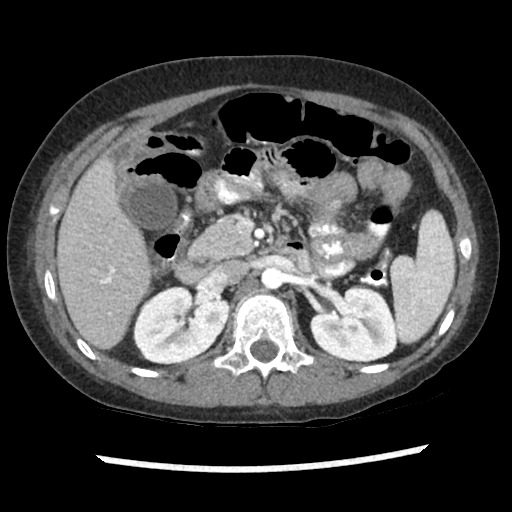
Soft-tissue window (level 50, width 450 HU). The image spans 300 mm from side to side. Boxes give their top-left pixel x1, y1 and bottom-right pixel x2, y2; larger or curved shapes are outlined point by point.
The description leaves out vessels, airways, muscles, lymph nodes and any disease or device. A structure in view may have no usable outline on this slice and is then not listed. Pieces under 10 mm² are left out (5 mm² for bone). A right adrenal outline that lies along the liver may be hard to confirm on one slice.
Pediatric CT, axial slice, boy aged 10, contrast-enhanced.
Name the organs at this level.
Spinal canal, liver, gallbladder, spleen, pancreas, duodenum, small intestine, large intestine, right kidney and left kidney.
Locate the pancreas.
At x1=186 y1=213 x2=255 y2=260; 7.6 cm².
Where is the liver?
Outline [99, 157, 108, 157, 113, 163, 115, 203, 141, 232, 150, 268, 149, 285, 133, 311, 127, 332, 120, 342, 106, 350, 91, 345, 72, 323, 62, 295, 56, 262, 58, 233, 72, 193]; 41.6 cm².
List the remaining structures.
- Spinal canal: x1=250 y1=338 x2=279 y2=362
- Gallbladder: x1=124 y1=180 x2=177 y2=229; 7.5 cm²
- Spleen: outline [430, 208, 443, 215, 449, 230, 455, 253, 453, 284, 436, 321, 414, 342, 401, 343, 396, 329, 390, 265, 400, 255, 416, 259, 420, 220]; 20.0 cm²
- Duodenum: x1=173 y1=256 x2=218 y2=284; x1=271 y1=239 x2=307 y2=254; 4.6 cm²
- Small intestine: outline [156, 130, 187, 132, 206, 139, 208, 149, 198, 155, 204, 172, 217, 168, 222, 155, 231, 146, 282, 148, 308, 137, 325, 141, 339, 160, 340, 167, 347, 172, 353, 174, 362, 163, 375, 160, 408, 172, 413, 184, 398, 213, 393, 204, 380, 194, 364, 195, 343, 210, 341, 223, 347, 230, 363, 230, 383, 243, 374, 257, 360, 260, 347, 274, 326, 278, 302, 271, 299, 267, 298, 257, 304, 256, 310, 248, 307, 234, 310, 219, 297, 205, 249, 199, 223, 205, 199, 218, 196, 216, 196, 192, 193, 189, 183, 193, 157, 178, 141, 178, 128, 183, 120, 181, 118, 167, 130, 142, 140, 134]; 63.2 cm²
- Large intestine: outline [184, 204, 188, 204, 193, 210, 193, 222, 187, 246, 183, 255, 171, 271, 158, 279, 154, 279, 148, 253, 148, 245, 158, 233, 165, 230, 176, 219]; outline [254, 89, 294, 93, 379, 122, 407, 138, 413, 145, 413, 156, 401, 167, 373, 158, 352, 165, 341, 160, 326, 141, 305, 135, 284, 145, 229, 144, 210, 124, 210, 116, 223, 101]; outline [385, 246, 389, 247, 393, 252, 393, 258, 388, 263, 386, 269, 386, 274, 389, 283, 388, 286, 385, 288, 376, 288, 362, 283, 359, 280, 361, 274, 370, 265, 378, 260, 380, 253]; x1=364 y1=202 x2=395 y2=239; 42.7 cm²
- Right kidney: outline [175, 286, 184, 287, 188, 291, 190, 312, 200, 300, 214, 297, 227, 303, 228, 316, 213, 343, 201, 353, 174, 363, 157, 363, 147, 359, 138, 348, 134, 339, 134, 325, 147, 300, 160, 291]; 18.2 cm²
- Left kidney: outline [353, 286, 364, 286, 378, 292, 389, 308, 396, 346, 381, 358, 353, 361, 336, 357, 324, 351, 312, 334, 310, 322, 315, 315, 333, 313, 341, 318, 352, 313, 344, 293]; 15.6 cm²
- Bones: x1=44 y1=271 x2=54 y2=298; x1=77 y1=339 x2=95 y2=359; x1=132 y1=368 x2=157 y2=377; outline [257, 295, 272, 296, 284, 305, 291, 320, 293, 342, 300, 352, 313, 359, 311, 363, 300, 364, 294, 372, 272, 367, 265, 376, 257, 366, 236, 374, 230, 369, 214, 365, 217, 358, 225, 356, 234, 346, 235, 316, 241, 303] with a hole [260, 337, 271, 339, 279, 346, 278, 354, 270, 362, 258, 361, 249, 351, 251, 343]; x1=361 y1=364 x2=387 y2=373; x1=439 y1=310 x2=453 y2=333; x1=460 y1=238 x2=470 y2=257
- Skin surface: outline [262, 54, 320, 56, 379, 70, 414, 88, 446, 119, 479, 167, 497, 217, 499, 266, 493, 298, 483, 325, 462, 353, 419, 386, 341, 419, 279, 425, 192, 424, 125, 413, 98, 403, 72, 386, 47, 362, 26, 333, 14, 306, 6, 268, 6, 238, 12, 202, 20, 180, 35, 152, 64, 113, 108, 80, 171, 60]